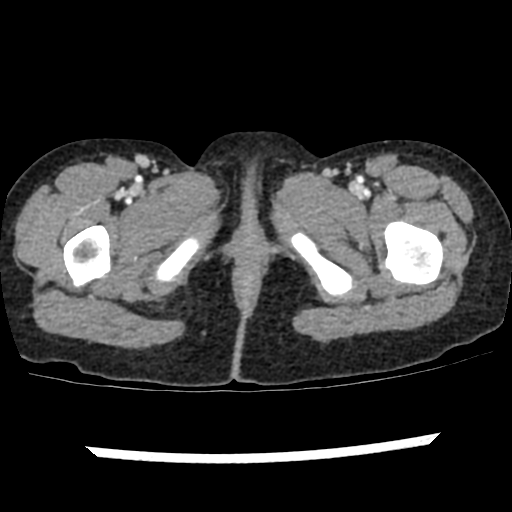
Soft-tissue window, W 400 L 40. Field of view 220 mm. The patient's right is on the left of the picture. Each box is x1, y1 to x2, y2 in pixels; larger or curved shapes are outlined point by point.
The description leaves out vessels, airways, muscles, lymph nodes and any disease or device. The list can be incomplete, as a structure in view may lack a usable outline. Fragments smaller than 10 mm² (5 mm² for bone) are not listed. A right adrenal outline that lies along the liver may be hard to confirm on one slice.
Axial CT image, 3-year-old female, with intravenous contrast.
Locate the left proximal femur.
Outline [393, 222, 409, 224, 433, 234, 438, 239, 442, 250, 442, 258, 439, 271, 434, 279, 420, 283, 399, 280, 394, 277, 386, 265, 388, 247, 385, 238, 386, 228].
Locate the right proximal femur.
At x1=64 y1=225 x2=109 y2=285.
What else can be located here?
Rectum: x1=239 y1=267 x2=255 y2=296
Other bones: outline [190, 238, 194, 239, 197, 242, 198, 246, 196, 250, 181, 269, 169, 280, 159, 279, 157, 276, 157, 271, 159, 267, 184, 241]; outline [297, 233, 301, 233, 309, 239, 315, 246, 317, 252, 323, 258, 330, 261, 350, 276, 351, 287, 347, 291, 341, 294, 331, 294, 323, 287, 312, 266, 295, 248, 291, 241, 291, 238]
Outer skin contour: outline [241, 131, 284, 134, 324, 153, 376, 141, 420, 141, 442, 147, 462, 158, 485, 180, 510, 215, 511, 272, 507, 299, 510, 304, 498, 324, 479, 339, 426, 363, 384, 373, 289, 385, 174, 387, 133, 383, 101, 379, 65, 365, 29, 359, 20, 350, 1, 303, 4, 298, 0, 272, 4, 213, 1, 208, 23, 172, 51, 150, 79, 140, 146, 140, 190, 157, 218, 138]